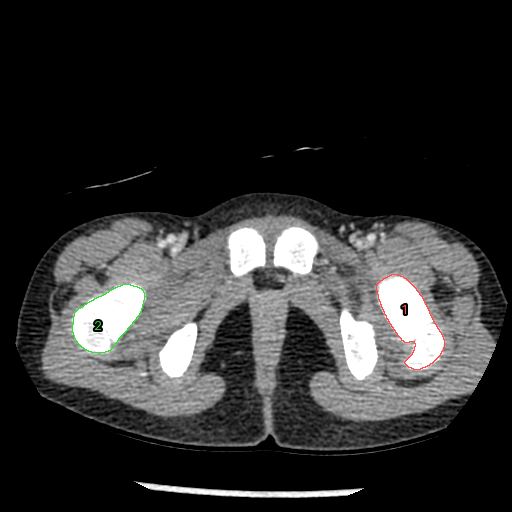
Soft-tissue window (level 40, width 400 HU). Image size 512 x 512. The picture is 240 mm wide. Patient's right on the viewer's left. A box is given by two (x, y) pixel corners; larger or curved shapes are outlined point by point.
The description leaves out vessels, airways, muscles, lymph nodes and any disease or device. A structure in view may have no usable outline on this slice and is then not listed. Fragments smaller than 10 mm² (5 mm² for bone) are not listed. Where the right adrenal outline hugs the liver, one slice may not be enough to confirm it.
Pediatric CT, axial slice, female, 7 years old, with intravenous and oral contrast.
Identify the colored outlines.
1: upper left femur
2: upper right femur
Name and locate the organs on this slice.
Upper right femur: outline (122, 284) (130, 284) (143, 290) (145, 296) (139, 315) (110, 350) (91, 352) (84, 349) (77, 343) (72, 332) (74, 312) (87, 302)
Upper left femur: outline (391, 274) (403, 276) (416, 288) (444, 339) (444, 347) (440, 355) (432, 363) (420, 369) (413, 369) (404, 363) (412, 353) (415, 344) (413, 341) (401, 340) (386, 318) (378, 299) (377, 283)
Remaining bones: outline (189, 323) (195, 324) (197, 329) (191, 359) (186, 369) (180, 376) (171, 377) (163, 370) (160, 364) (159, 353) (167, 343) (169, 338) (176, 331); outline (242, 228) (251, 228) (261, 236) (265, 246) (265, 262) (263, 265) (255, 266) (241, 275) (236, 275) (231, 270) (230, 265) (230, 249) (228, 246) (229, 238) (233, 232); outline (291, 227) (298, 227) (307, 231) (312, 235) (317, 244) (317, 248) (312, 258) (311, 269) (303, 274) (294, 272) (285, 266) (274, 264) (274, 249) (277, 240) (285, 230); outline (344, 310) (346, 310) (355, 321) (364, 321) (370, 324) (373, 330) (377, 359) (371, 372) (363, 379) (356, 378) (350, 371) (346, 361) (340, 327) (340, 317)
Body surface (skin): outline (258, 192) (304, 196) (351, 214) (405, 215) (430, 220) (463, 234) (484, 253) (501, 285) (505, 310) (497, 339) (477, 383) (443, 427) (417, 439) (359, 451) (302, 451) (271, 444) (242, 448) (194, 447) (157, 441) (103, 425) (54, 403) (40, 391) (20, 353) (17, 323) (32, 274) (58, 238) (72, 228) (102, 216) (136, 211) (196, 214) (236, 196)